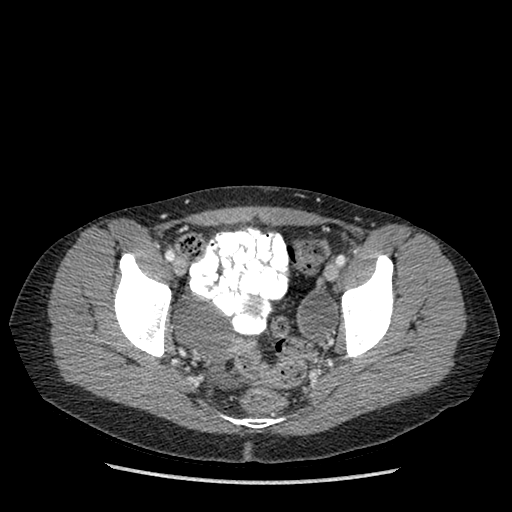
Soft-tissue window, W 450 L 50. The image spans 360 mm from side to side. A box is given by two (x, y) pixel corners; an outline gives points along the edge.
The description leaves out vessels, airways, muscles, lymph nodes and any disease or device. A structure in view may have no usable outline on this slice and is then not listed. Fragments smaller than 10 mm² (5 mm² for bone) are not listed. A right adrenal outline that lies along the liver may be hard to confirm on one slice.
Transverse CT slice, 16 y, girl, IV and oral contrast given.
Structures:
- Small intestine: outline (246, 228) (277, 232) (287, 252) (285, 291) (269, 301) (271, 307) (266, 326) (253, 334) (239, 333) (223, 309) (191, 289) (189, 276) (190, 266) (206, 256) (208, 244) (215, 235)
- Large intestine: (174, 232)-(206, 262); outline (276, 314) (283, 314) (288, 318) (291, 335) (310, 342) (317, 349) (316, 354) (309, 361) (305, 378) (297, 386) (286, 390) (264, 387) (245, 379) (236, 371) (233, 361) (228, 356) (230, 347) (237, 339) (249, 337) (256, 341) (265, 361) (271, 365) (274, 364) (276, 357) (270, 325); (288, 236)-(331, 281)
- Rectum: (239, 387)-(288, 414)
- Uterus and cervix: (244, 296)-(262, 317)
- Gonads (ovaries): outline (187, 292) (201, 296) (212, 303) (230, 321) (232, 339) (223, 359) (214, 360) (194, 353) (184, 346) (176, 336) (173, 326) (174, 310) (181, 296); (297, 289)-(337, 342)
- Skeleton: outline (125, 254) (132, 254) (143, 272) (165, 284) (170, 290) (171, 298) (163, 336) (164, 349) (159, 356) (147, 353) (133, 345) (121, 330) (116, 318) (114, 299) (121, 277) (120, 260); outline (223, 416) (227, 416) (234, 419) (283, 419) (279, 422) (264, 427) (254, 428) (243, 424) (233, 423) (228, 419) (225, 419); outline (379, 255) (386, 256) (393, 265) (391, 276) (393, 302) (389, 325) (374, 346) (359, 356) (350, 357) (346, 350) (342, 296) (350, 288) (355, 288) (370, 278)
- Outer skin contour: outline (222, 186) (282, 186) (319, 192) (398, 216) (456, 250) (481, 281) (497, 320) (495, 344) (468, 396) (427, 423) (385, 443) (326, 459) (296, 463) (219, 463) (165, 455) (116, 439) (51, 404) (32, 379) (11, 325) (18, 294) (38, 259) (65, 235) (106, 214)